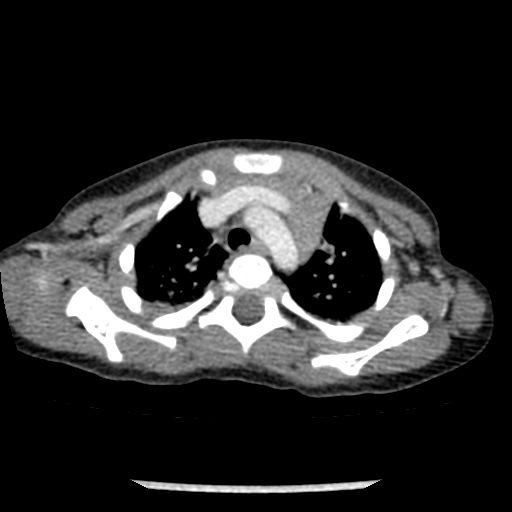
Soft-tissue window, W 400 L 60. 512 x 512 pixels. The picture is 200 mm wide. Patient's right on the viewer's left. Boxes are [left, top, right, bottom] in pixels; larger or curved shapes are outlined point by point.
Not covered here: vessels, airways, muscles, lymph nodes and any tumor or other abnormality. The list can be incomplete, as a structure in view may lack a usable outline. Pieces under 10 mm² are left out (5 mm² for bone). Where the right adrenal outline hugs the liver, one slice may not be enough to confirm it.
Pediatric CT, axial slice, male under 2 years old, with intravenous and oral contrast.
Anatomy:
| Label | Position |
|---|---|
| Right lung | outline 187,196 197,199 199,219 222,247 225,258 215,278 197,299 175,306 148,301 136,288 136,245 154,224; 10.3 cm² |
| Thymus | outline 230,176 255,176 285,180 324,196 328,204 317,245 304,252 300,249 290,221 290,200 283,192 255,183 241,184 227,191 219,192 216,188 218,184; 4.1 cm² |
| Spinal canal | [235, 295, 261, 321] |
| Esophagus | [252, 242, 268, 254] |
| Left lung | outline 332,212 354,220 362,227 375,250 380,272 379,286 372,302 344,315 307,309 294,298 290,288 290,279 316,252 325,253 325,262 329,265 336,259 336,248 324,235 326,222; 9.1 cm² |
| Bones | outline 83,286 100,298 117,317 151,334 173,337 175,339 175,346 170,348 158,341 136,333 118,331 114,336 114,340 122,357 119,361 111,360 107,355 104,345 86,329 82,321 77,316 70,316 66,313 67,305 72,296; [119, 244, 133, 273]; [121, 286, 141, 312]; outline 208,291 211,291 213,294 212,300 200,309 182,327 167,329 156,327 152,323 156,318 160,316 177,312 181,309 186,308 203,297; [158, 192, 181, 218]; outline 226,296 231,296 233,298 231,315 242,326 251,326 263,318 265,314 264,299 268,296 275,300 280,316 289,324 268,331 257,338 247,350 244,351 242,344 221,325 216,323 208,324 204,327 200,327 199,325 199,318 214,310; [201, 170, 215, 184]; [224, 254, 271, 290]; [234, 154, 281, 174]; outline 285,292 287,292 289,297 296,305 310,317 331,325 359,325 362,327 360,333 353,339 346,342 341,342 329,338 314,323 291,310 282,303 282,295; outline 414,314 418,315 426,322 426,332 422,335 407,339 399,345 387,347 379,351 364,363 355,375 349,375 330,365 321,365 317,367 312,365 312,360 319,355 350,353 365,350 380,342 394,326 408,316; [373, 230, 389, 260]; [375, 278, 394, 310] |
| Skin surface | outline 232,138 288,140 327,148 368,164 412,190 433,214 448,255 487,290 493,309 493,326 480,352 463,365 407,389 386,394 325,398 231,381 180,385 119,381 40,359 26,352 17,342 1,309 4,304 0,282 1,246 39,227 74,195 106,176 183,146 |